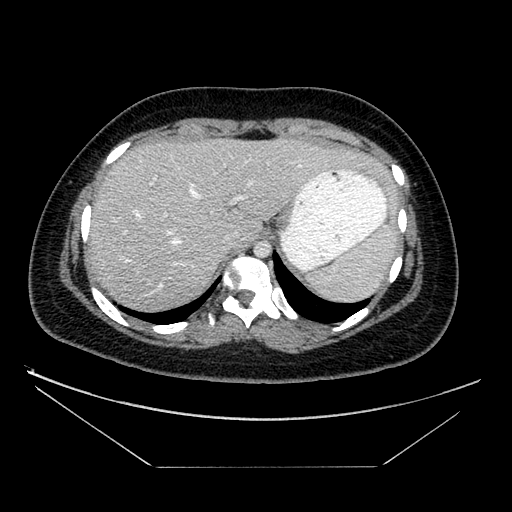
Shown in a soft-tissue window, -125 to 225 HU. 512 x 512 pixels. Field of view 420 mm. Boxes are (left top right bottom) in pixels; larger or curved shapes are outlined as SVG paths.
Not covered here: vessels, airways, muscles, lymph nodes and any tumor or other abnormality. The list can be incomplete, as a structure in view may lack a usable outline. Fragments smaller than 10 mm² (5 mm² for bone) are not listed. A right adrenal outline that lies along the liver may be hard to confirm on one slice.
CT, axial slice, 13 y, female, with intravenous and oral contrast.
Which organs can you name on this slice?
Spinal canal, right lung, left lung, liver, spleen and stomach.
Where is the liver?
Outline M211 138L245 141L291 139L369 154L383 162L393 177L397 191L396 220L394 223L389 220L386 192L372 174L348 167L321 169L304 179L279 212L264 222L249 247L233 251L224 258L198 296L176 307L155 312L123 305L99 282L89 253L92 207L105 175L123 154L139 145Z; 195.3 cm².
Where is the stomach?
Outline M330 169L353 170L373 178L385 196L386 216L371 234L338 257L321 267L300 273L288 263L280 249L276 221L309 178Z; 54.2 cm².
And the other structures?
Spinal canal: (238 290 254 303)
Right lung: outline M204 295H206L204 301L196 309L180 321H174L172 323H153L136 315V313L157 314L160 312L174 310L182 306H185Z; 4.8 cm²
Left lung: outline M275 256H278L282 264L308 291L322 300L335 304H355L363 302L364 305L354 313L339 321H316L305 317L289 303L284 294L274 269Z; 13.3 cm²
Spleen: outline M385 223L390 224L395 230V248L383 279L371 295L357 301H337L320 294L305 279V275L329 265L363 242Z; 25.9 cm²
Bones: (81 206 91 240); outline M94 289L101 293L119 312L121 317L126 322V325L112 319L101 309L94 298L92 291Z; outline M127 142L129 143V145L123 153L113 161L108 163L106 160L110 153L118 146Z; (154 322 186 334); (209 317 213 324); outline M242 256L255 258L267 267L271 289L273 290L278 287L281 290L283 297L296 315L294 318H289L279 308L277 310L279 316L276 318L270 317L262 310L246 327L244 321L238 315L224 309L223 303L229 296L236 300L241 308L248 309L251 307L250 302L255 293L250 289L240 287L242 277L233 264L235 259Z; (224 275 231 285); outline M365 308L367 309V313L360 320L344 329L337 331L334 330V328L340 326L349 317Z; (389 257 401 281); (392 165 404 184); (397 209 406 231)
Skin surface: outline M192 86L328 88L372 104L406 132L425 158L441 191L453 230L459 269L453 314L442 336L427 352L406 365L362 377L297 385H230L161 377L125 367L65 345L39 325L28 295V266L38 222L60 177L88 141L126 108L154 94Z